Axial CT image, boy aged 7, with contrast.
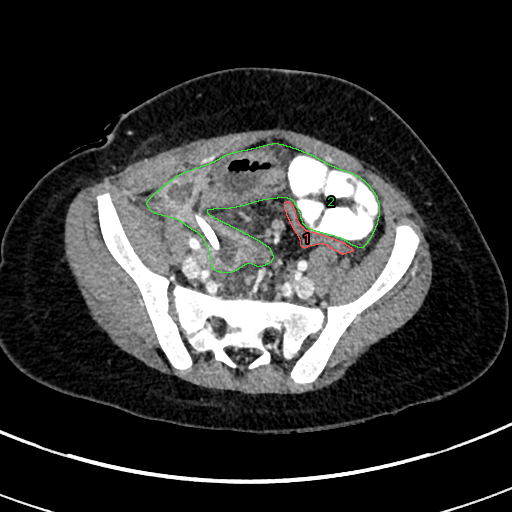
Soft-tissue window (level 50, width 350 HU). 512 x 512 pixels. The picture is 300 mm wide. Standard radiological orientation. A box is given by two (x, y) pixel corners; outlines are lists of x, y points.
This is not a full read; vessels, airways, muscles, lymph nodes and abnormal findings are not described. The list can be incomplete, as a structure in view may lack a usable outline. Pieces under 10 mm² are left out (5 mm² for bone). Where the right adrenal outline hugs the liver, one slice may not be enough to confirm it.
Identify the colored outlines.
1: large intestine
2: small intestine
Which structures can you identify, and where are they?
Small intestine: outline (272, 143) (311, 154) (359, 176) (370, 186) (377, 196) (379, 216) (371, 237) (363, 247) (306, 227) (289, 198) (263, 199) (236, 207) (207, 210) (215, 218) (268, 246) (273, 255) (271, 262) (262, 266) (247, 263) (234, 271) (221, 272) (212, 268) (208, 248) (196, 231) (177, 219) (154, 213) (146, 204) (156, 191) (183, 172) (232, 152). Large intestine at outline (286, 201) (288, 201) (293, 206) (297, 220) (306, 230) (341, 241) (351, 247) (353, 250) (342, 254) (322, 243) (302, 247) (300, 245) (300, 240) (286, 215) (284, 209) (284, 202). Skeleton: outline (106, 193) (135, 254) (151, 272) (168, 281) (167, 313) (176, 325) (179, 337) (191, 360) (190, 366) (185, 369) (175, 367) (163, 350) (137, 284) (115, 259) (104, 241) (97, 197); outline (177, 286) (224, 301) (284, 302) (318, 309) (323, 318) (321, 326) (309, 333) (290, 357) (284, 354) (285, 333) (271, 326) (265, 327) (260, 333) (260, 341) (269, 354) (269, 361) (253, 368) (249, 366) (263, 354) (261, 349) (246, 345) (224, 346) (224, 353) (235, 365) (232, 367) (216, 359) (212, 349) (199, 350) (188, 340) (176, 309) (174, 290) with a hole (212, 314) (223, 317) (228, 323) (222, 340) (217, 340) (209, 327) (202, 328) (205, 319); outline (399, 226) (408, 226) (418, 237) (417, 246) (406, 270) (383, 295) (358, 313) (350, 322) (314, 380) (304, 383) (296, 382) (291, 376) (292, 370) (325, 327) (328, 308) (355, 301) (373, 285) (392, 253) (396, 229). Outer skin contour at outline (238, 67) (303, 70) (352, 82) (393, 109) (445, 170) (471, 211) (510, 294) (510, 329) (503, 345) (491, 365) (469, 386) (443, 399) (364, 423) (319, 431) (252, 435) (148, 421) (70, 397) (36, 382) (1, 354) (1, 231) (23, 198) (64, 156) (75, 149) (90, 148) (126, 111) (186, 80).